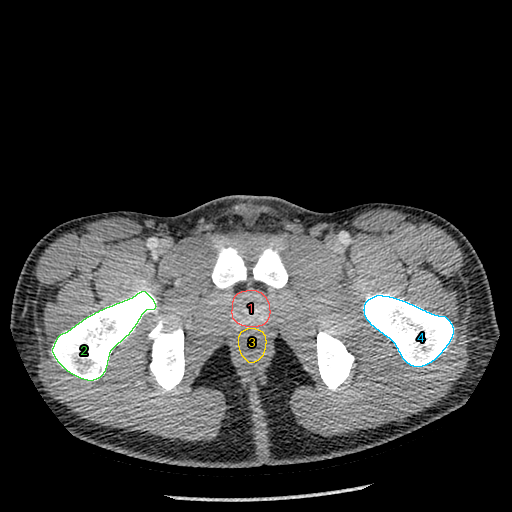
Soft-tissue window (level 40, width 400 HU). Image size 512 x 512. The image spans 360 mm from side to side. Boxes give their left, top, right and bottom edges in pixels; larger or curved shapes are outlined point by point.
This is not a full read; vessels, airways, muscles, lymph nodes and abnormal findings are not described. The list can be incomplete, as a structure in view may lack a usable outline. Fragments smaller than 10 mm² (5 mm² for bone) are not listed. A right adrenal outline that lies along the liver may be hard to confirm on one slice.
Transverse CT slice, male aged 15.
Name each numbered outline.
1: prostate gland
2: upper right femur
3: rectum
4: upper left femur
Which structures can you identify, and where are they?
Upper right femur: outline (141, 291) (145, 291) (156, 306) (154, 309) (147, 309) (129, 334) (110, 351) (105, 371) (100, 377) (93, 380) (80, 378) (67, 371) (57, 361) (52, 348) (60, 334) (95, 312) (131, 298)
Prostate gland: outline (246, 290) (256, 290) (261, 292) (266, 297) (269, 303) (269, 317) (267, 321) (262, 325) (245, 326) (237, 323) (232, 318) (231, 310) (233, 298) (237, 293)
Rectum: outline (247, 328) (258, 329) (262, 331) (265, 335) (266, 343) (263, 355) (254, 362) (248, 362) (241, 355) (238, 346) (238, 336) (241, 331)
Upper left femur: outline (376, 295) (393, 297) (432, 314) (445, 316) (453, 327) (449, 343) (431, 362) (422, 366) (410, 365) (402, 358) (395, 344) (371, 325) (364, 315) (365, 302)
Remaining bones: outline (158, 324) (161, 325) (159, 331) (161, 334) (170, 334) (176, 330) (180, 330) (183, 333) (184, 371) (179, 382) (170, 389) (165, 389) (158, 383) (150, 368) (152, 361) (152, 349) (156, 340) (155, 337) (150, 335) (150, 333); outline (228, 248) (232, 248) (243, 262) (245, 267) (245, 278) (240, 279) (227, 287) (219, 287) (213, 281) (212, 274) (221, 253); outline (267, 249) (273, 251) (277, 255) (287, 274) (287, 280) (285, 284) (281, 287) (269, 285) (264, 281) (256, 279) (254, 277) (253, 270) (260, 257); outline (321, 332) (328, 332) (333, 338) (342, 343) (346, 350) (353, 357) (348, 376) (335, 389) (331, 389) (327, 386) (320, 375) (318, 367) (317, 337)
Body surface (skin): outline (234, 195) (271, 196) (316, 212) (335, 212) (362, 204) (398, 204) (426, 210) (452, 224) (470, 243) (484, 268) (497, 321) (495, 344) (466, 400) (444, 417) (379, 447) (299, 465) (235, 469) (173, 467) (119, 455) (77, 437) (37, 388) (12, 332) (12, 301) (28, 255) (47, 233) (76, 218) (106, 212) (174, 216) (212, 200)